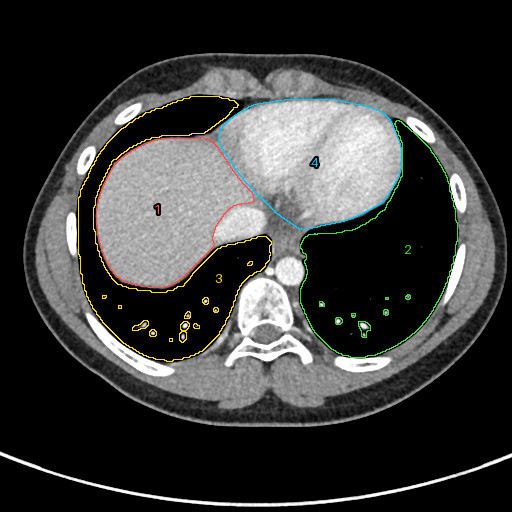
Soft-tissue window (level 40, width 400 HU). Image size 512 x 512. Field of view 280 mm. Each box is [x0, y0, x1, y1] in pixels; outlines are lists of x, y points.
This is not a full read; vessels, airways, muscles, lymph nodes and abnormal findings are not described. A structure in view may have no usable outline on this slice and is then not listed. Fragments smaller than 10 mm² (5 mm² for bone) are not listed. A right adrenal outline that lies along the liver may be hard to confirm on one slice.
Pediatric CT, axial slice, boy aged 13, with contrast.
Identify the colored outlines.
1: liver
2: left lung
3: right lung
4: heart
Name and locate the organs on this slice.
- Vertebral canal: [252, 323, 279, 343]
- Right lung: outline 190,96 219,96 234,100 238,105 204,133 152,137 130,147 111,162 93,208 95,242 105,268 118,284 138,290 165,292 182,286 221,246 257,236 266,236 271,244 269,260 241,284 219,334 202,351 166,361 143,355 123,343 92,308 80,273 78,197 96,157 121,128 145,112; area 51.5 cm²
- Left lung: outline 396,120 430,148 445,172 457,222 455,255 438,301 414,333 375,355 350,357 331,349 314,332 304,313 300,288 307,270 304,263 306,255 300,244 308,234 354,229 385,208 402,175 402,143 394,124 with a hole 359,321 370,326 365,337 361,335; area 63.1 cm²
- Heart: outline 284,99 335,99 374,108 390,119 401,147 401,168 392,189 380,204 344,221 301,229 277,214 252,190 221,148 218,139 220,129 248,106; area 54.1 cm²
- Esophagus: [272, 230, 298, 257]; area 1.9 cm²
- Liver: outline 200,137 211,140 218,147 252,192 254,200 234,205 223,215 213,233 214,246 175,283 148,287 121,280 106,262 96,225 98,198 111,168 125,154 152,140; area 49.3 cm²
- Bone: [66, 213, 75, 254]; [77, 146, 95, 173]; outline 87,314 91,315 111,336 126,348 148,360 163,366 167,366 173,371 165,376 154,376 144,373 135,368 114,353 98,337 88,321 86,315; [115, 104, 140, 124]; outline 258,278 275,282 285,293 292,322 286,330 267,321 260,323 254,326 246,336 255,343 267,345 288,334 309,352 310,362 304,363 296,352 285,351 271,360 245,355 235,358 230,365 226,365 230,354 246,336 240,329 238,318 241,294 250,282; [335, 357, 389, 372]; outline 409,117 415,118 425,124 432,132 434,140 432,142 429,142 415,132 407,123 407,119; outline 462,245 465,247 462,270 452,294 445,302 444,298 448,287 450,275 452,272 456,255 460,246; [450, 174, 466, 211]
- Body surface (skin): outline 206,52 324,54 370,66 402,84 432,108 453,129 481,169 510,240 510,270 495,310 473,344 446,371 406,399 371,415 332,425 228,427 196,423 151,409 115,389 77,361 42,320 24,274 24,236 36,197 66,143 84,119 135,72 168,58